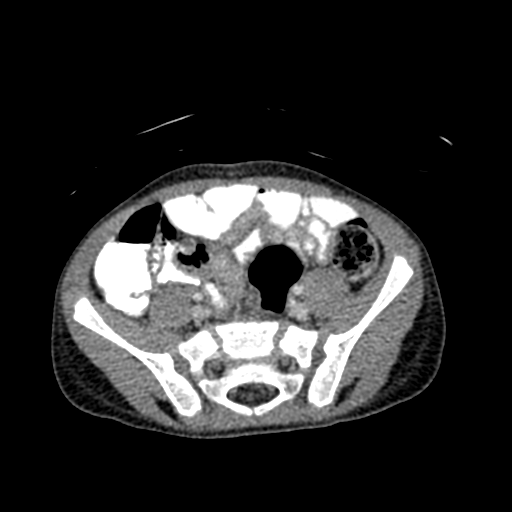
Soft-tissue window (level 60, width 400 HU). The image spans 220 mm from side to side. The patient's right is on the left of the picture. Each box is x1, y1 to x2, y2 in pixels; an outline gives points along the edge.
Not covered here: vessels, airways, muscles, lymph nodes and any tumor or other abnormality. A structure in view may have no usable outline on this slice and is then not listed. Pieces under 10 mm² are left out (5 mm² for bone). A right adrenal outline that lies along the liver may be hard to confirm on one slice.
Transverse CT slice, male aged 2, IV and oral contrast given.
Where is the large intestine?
Outline [155, 200, 163, 204, 167, 217, 179, 230, 209, 241, 212, 263, 199, 286, 179, 280, 161, 281, 155, 287, 144, 314, 131, 317, 113, 310, 103, 300, 95, 284, 92, 265, 126, 217]; outline [277, 243, 285, 244, 296, 252, 303, 262, 304, 272, 290, 287, 283, 312, 279, 315, 273, 315, 248, 307, 248, 265, 263, 247]; outline [354, 218, 362, 219, 369, 226, 379, 253, 376, 270, 367, 279, 357, 284, 350, 283, 341, 277, 328, 262, 332, 241, 337, 230]; 25.5 cm².
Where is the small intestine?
Outline [230, 185, 273, 188, 330, 198, 350, 206, 361, 215, 348, 218, 333, 230, 324, 266, 308, 268, 299, 252, 288, 243, 271, 241, 261, 246, 246, 263, 244, 301, 239, 313, 231, 319, 218, 320, 202, 291, 214, 264, 213, 242, 180, 227, 170, 217, 164, 203, 186, 194]; 22.3 cm².
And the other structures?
- Bones: outline [83, 297, 88, 300, 102, 320, 129, 344, 145, 352, 168, 353, 170, 355, 173, 361, 173, 369, 189, 383, 199, 398, 200, 408, 193, 415, 183, 415, 178, 411, 152, 371, 140, 359, 125, 348, 74, 319, 74, 306]; outline [203, 330, 208, 331, 217, 344, 217, 354, 214, 353, 203, 360, 200, 372, 193, 372, 191, 370, 190, 362, 179, 352, 178, 346]; outline [250, 363, 268, 365, 281, 375, 301, 374, 303, 378, 299, 390, 292, 399, 286, 399, 271, 409, 256, 414, 254, 409, 277, 397, 280, 390, 272, 384, 253, 380, 231, 387, 225, 394, 226, 398, 236, 404, 249, 408, 252, 412, 248, 415, 237, 412, 217, 402, 199, 385, 200, 381, 204, 379, 218, 381, 226, 377, 232, 369]; x1=215 y1=322 x2=278 y2=358; x1=279 y1=325 x2=317 y2=368; outline [395, 256, 401, 256, 405, 259, 412, 274, 401, 290, 372, 319, 356, 340, 349, 352, 331, 401, 317, 406, 309, 400, 308, 394, 316, 370, 326, 357, 324, 345, 328, 337, 331, 334, 344, 333, 359, 323, 377, 299]
- Skin surface: outline [250, 160, 288, 161, 322, 172, 381, 205, 416, 234, 433, 266, 445, 317, 443, 353, 432, 380, 413, 397, 366, 417, 312, 429, 232, 438, 169, 435, 125, 425, 78, 408, 60, 388, 51, 357, 56, 287, 77, 244, 101, 218, 170, 170, 195, 163]